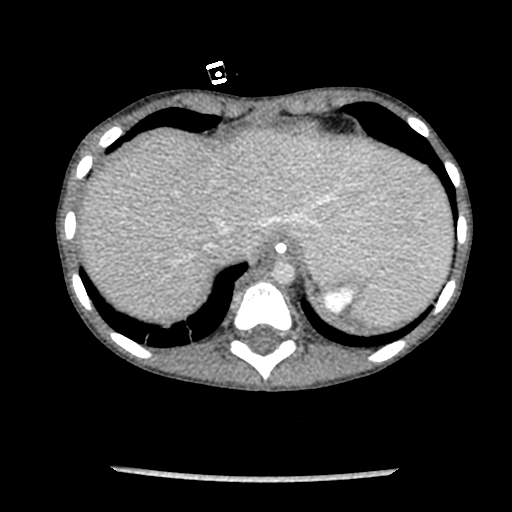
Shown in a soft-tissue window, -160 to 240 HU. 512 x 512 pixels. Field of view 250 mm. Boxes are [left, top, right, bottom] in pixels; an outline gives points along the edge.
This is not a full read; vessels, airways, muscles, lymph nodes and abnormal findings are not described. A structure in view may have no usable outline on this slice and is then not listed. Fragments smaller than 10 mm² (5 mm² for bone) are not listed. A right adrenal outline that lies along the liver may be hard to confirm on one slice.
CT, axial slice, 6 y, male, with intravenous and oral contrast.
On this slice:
| Label | Position |
|---|---|
| Liver | outline 254,127 356,133 418,160 436,176 449,204 452,234 446,250 403,259 350,281 319,283 304,259 299,242 289,234 273,233 257,253 219,269 200,303 176,321 143,320 114,306 85,270 78,243 84,196 102,163 130,140 150,130 170,128 215,136; 120.6 cm² |
| Right lung | outline 83,276 87,278 97,294 115,312 142,324 155,326 165,330 182,322 187,329 186,335 188,341 186,343 161,347 150,345 148,343 150,337 149,332 140,342 117,331 106,321 96,307 86,290; outline 167,108 180,108 198,114 216,116 218,118 218,121 213,126 207,129 202,129 200,131 192,131 176,125 158,125 155,127 143,129 129,138 125,138 125,136 141,120 155,112 165,110; outline 241,264 244,265 245,268 233,281 229,304 222,319 212,331 199,339 193,339 192,330 188,325 188,319 207,302 212,294 214,284 218,276 226,269; 11.8 cm² |
| Spinal canal | [249, 323, 279, 356] |
| Esophagus | [270, 239, 292, 258] |
| Left lung | outline 304,304 306,304 327,325 348,336 357,336 359,338 371,338 374,336 382,336 385,334 397,332 409,326 411,327 406,333 391,341 386,341 383,343 377,343 373,345 347,345 344,343 340,343 338,341 334,341 317,330 305,313 303,308; outline 358,102 371,102 385,108 428,142 453,185 455,193 453,203 442,180 427,163 370,134 355,116 344,110 349,104; 9.1 cm² |
| Stomach | [316, 284, 358, 317]; 2.2 cm² |
| Spleen | outline 445,253 449,253 451,257 447,275 433,299 413,320 387,332 366,331 353,321 350,312 363,285 369,279 402,262; 11.9 cm² |
| Bones | [64, 212, 76, 238]; [72, 274, 90, 309]; [76, 156, 92, 178]; [99, 127, 121, 146]; [111, 333, 150, 357]; outline 289,340 293,342 295,349 289,355 280,360 271,369 266,378 250,363 233,353 231,350 232,342 238,341 245,344 252,353 261,356 266,356 278,349 283,342; [235, 282, 290, 330]; [370, 341, 403, 361]; [408, 118, 428, 136]; [436, 281, 454, 312]; [446, 162, 459, 185]; [457, 216, 466, 242] |
| Skin surface | outline 328,86 367,90 402,104 425,123 457,167 471,214 471,245 461,289 439,326 408,353 374,373 301,391 244,391 181,381 147,371 107,347 86,324 72,300 56,240 56,210 62,182 70,159 84,137 123,108 164,92 207,89 244,97 265,97 |